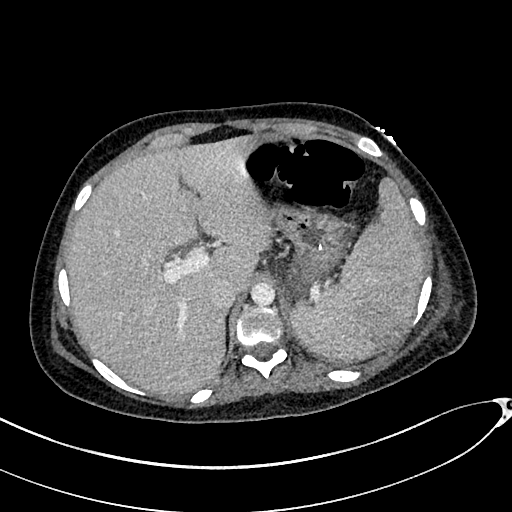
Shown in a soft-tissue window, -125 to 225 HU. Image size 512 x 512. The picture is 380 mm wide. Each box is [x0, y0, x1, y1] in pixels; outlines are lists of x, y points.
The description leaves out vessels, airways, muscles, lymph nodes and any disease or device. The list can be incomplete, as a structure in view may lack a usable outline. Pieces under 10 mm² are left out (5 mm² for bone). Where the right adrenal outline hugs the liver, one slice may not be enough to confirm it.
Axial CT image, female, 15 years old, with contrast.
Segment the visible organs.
Vertebral canal: [252, 341, 272, 360]
Liver: outline 262,132 275,132 286,138 258,143 243,160 245,173 269,212 270,240 267,249 257,254 258,262 251,282 233,298 227,313 225,356 221,368 207,385 188,394 161,395 130,385 82,342 72,323 65,249 76,216 103,177 137,156
Spleen: outline 384,176 392,178 399,186 420,239 423,274 419,296 403,331 384,350 353,362 319,359 296,341 290,326 290,311 340,277 348,255 376,210 378,183
Stomach: outline 273,205 289,205 330,213 350,223 355,231 350,246 328,281 298,299 287,294 283,283 295,246 275,223 271,212
Large bowel: outline 291,136 332,140 364,158 367,171 349,209 338,213 275,201 264,197 255,187 244,165 247,155 260,144 285,141
Bone: [58, 270, 69, 305]; outline 86,186 90,187 90,194 84,203 78,209 76,209 76,199 79,193; outline 95,359 100,361 128,386 143,393 142,394 128,391 106,379 96,369 93,362; [191, 389, 211, 403]; outline 239,321 241,321 241,328 245,336 249,336 253,332 261,331 269,335 273,339 271,341 260,340 250,345 242,343 237,336 237,325; outline 280,349 282,349 285,352 286,356 282,361 271,368 267,377 265,377 256,368 247,366 242,362 243,357 246,355 250,355 260,362 269,361 273,357 273,355; [328, 370, 358, 381]; outline 362,138 371,140 377,146 381,154 375,156 360,148 358,144; [410, 198, 425, 224]; outline 427,278 429,278 431,281 429,297 420,317 414,322 418,314 419,297 421,294 423,284
Body surface (skin): outline 274,102 327,104 360,116 386,133 427,180 453,223 475,283 475,320 465,341 449,355 392,385 332,409 295,417 235,423 170,423 114,413 65,392 46,374 34,352 30,335 30,298 46,227 80,160 107,134 145,116